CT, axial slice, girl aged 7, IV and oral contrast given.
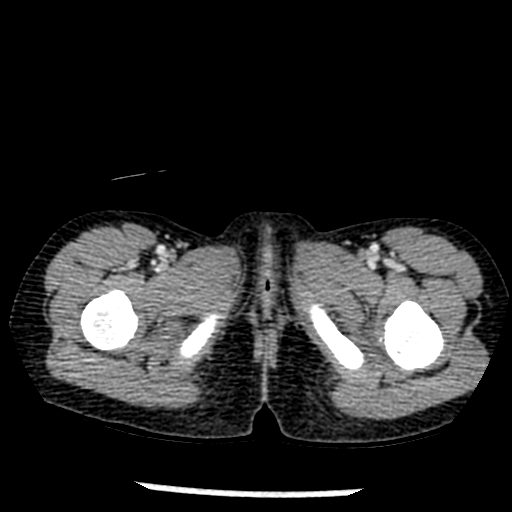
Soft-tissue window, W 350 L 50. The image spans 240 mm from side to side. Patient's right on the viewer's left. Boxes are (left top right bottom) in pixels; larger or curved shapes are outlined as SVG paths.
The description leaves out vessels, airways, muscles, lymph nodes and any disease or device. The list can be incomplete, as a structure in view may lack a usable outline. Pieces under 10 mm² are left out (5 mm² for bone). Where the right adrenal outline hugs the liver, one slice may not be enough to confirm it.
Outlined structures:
The right proximal femur is at outline M114 290L124 293L137 319V328L126 344L120 347L102 349L92 344L84 335L81 327V317L86 306L92 300Z. The left proximal femur is at outline M404 301L415 302L437 326L442 339L438 351L431 359L419 366L410 368L396 362L385 343L386 323L395 309Z. Other bones at outline M211 315H215L217 317L214 319L215 323L213 326V330L206 339L204 344L196 353L188 357L184 356L181 353L180 349L183 342L200 324Z; outline M314 305L323 310L336 329L347 338L362 354L363 360L359 367L351 369L340 363L317 332L310 311Z. Skin surface at outline M101 210L150 212L201 232L216 231L236 217L258 210L293 213L324 228L394 217L440 219L462 227L485 247L507 285L509 300L489 359L472 391L445 424L420 435L378 443L318 444L293 439L270 419L262 418L238 437L190 439L83 419L57 409L38 389L18 349L12 330L11 310L26 270L48 238L73 218Z.